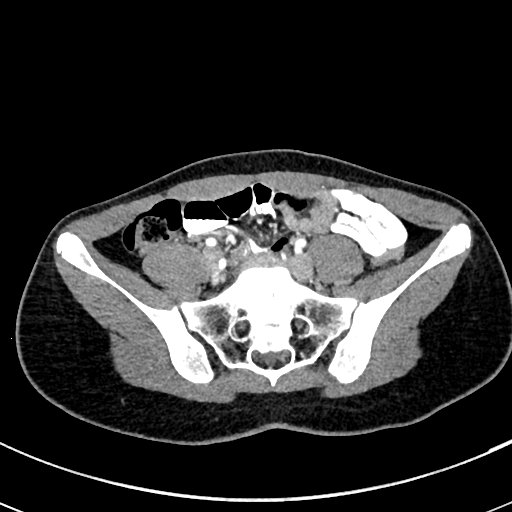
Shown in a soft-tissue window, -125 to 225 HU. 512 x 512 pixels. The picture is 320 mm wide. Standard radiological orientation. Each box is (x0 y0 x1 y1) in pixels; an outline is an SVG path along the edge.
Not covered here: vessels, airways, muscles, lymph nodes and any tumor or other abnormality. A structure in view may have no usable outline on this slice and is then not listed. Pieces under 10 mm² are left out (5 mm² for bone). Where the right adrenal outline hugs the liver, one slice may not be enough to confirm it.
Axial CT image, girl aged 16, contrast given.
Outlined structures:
- Large bowel: (121 198 182 255); outline M403 244L404 252L400 259L384 267H375L371 264L370 258L372 256H379L388 249L395 248Z
- Small bowel: outline M257 181L274 190L340 188L357 191L394 214L404 225L407 237L403 243L372 255L363 251L352 237L342 233L292 231L276 208L273 210L275 219L270 213L254 216L247 213L238 221L230 219L228 222L238 226L261 247L286 236L289 245L279 254L255 253L244 237L223 226L197 234L185 230L181 211L183 201L220 198Z
- Bone: outline M459 224L469 229V245L460 253L423 271L396 297L375 330L363 371L346 383L329 371L336 349L348 333L346 328L328 341L313 362L283 373L273 384L264 375L250 369L228 366L199 331L189 329V334L203 347L212 372L210 380L204 383L190 381L175 368L156 325L125 293L72 264L56 248L63 233L76 236L110 280L141 303L160 310L179 309L184 302L209 300L231 286L248 268L275 266L285 268L295 282L320 295L367 303L405 282L428 260L450 229Z with a hole M294 315L308 323L306 332L295 334L291 331L289 322Z with a hole M237 318L246 319L251 325L247 339L240 344L227 333Z with a hole M255 349L261 352L287 349L292 358L282 368L265 370L251 360V352Z
- Body surface (skin): outline M272 148L339 158L439 190L464 204L486 229L510 274V360L480 388L421 421L356 435L327 436L274 429L213 444L176 445L96 427L46 399L22 369L16 349L15 325L22 292L52 229L80 208L117 196L192 162L221 154Z